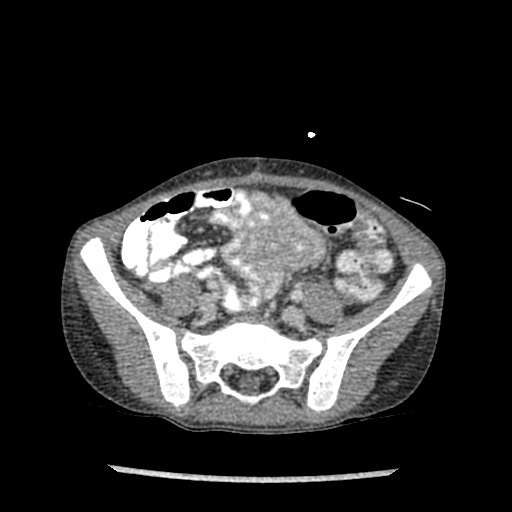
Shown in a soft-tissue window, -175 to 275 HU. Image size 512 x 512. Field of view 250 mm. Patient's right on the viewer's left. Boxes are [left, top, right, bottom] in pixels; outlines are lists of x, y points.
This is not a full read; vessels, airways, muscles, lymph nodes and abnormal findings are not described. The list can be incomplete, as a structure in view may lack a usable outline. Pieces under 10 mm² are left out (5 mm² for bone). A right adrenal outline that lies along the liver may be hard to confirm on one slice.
Transverse CT slice, 6 y, boy, IV and oral contrast given.
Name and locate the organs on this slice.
| Organ or tissue | Where |
|---|---|
| Small bowel | outline 239,190 263,192 285,199 303,225 327,241 323,255 314,265 288,273 275,294 262,304 249,310 230,311 224,308 220,294 193,273 178,273 164,283 148,284 124,267 121,261 124,246 135,238 145,237 155,224 163,221 176,222 179,232 195,242 214,247 230,242 233,232 214,223 210,213 231,205 |
| Large bowel | outline 219,186 232,186 235,188 235,193 230,204 204,207 177,218 166,217 158,219 142,235 123,241 122,237 126,228 152,204 180,192; outline 318,189 332,190 354,199 371,211 387,231 393,266 383,277 384,290 371,302 344,299 336,288 335,261 339,253 351,245 350,239 336,239 316,229 303,219 292,203 293,196 |
| Bone | outline 93,238 98,238 101,242 114,279 129,302 148,319 169,328 175,334 177,353 188,373 189,396 185,403 176,406 166,400 161,391 155,363 144,331 133,315 108,292 103,291 103,286 83,260 80,252; outline 241,322 262,324 291,340 301,342 314,338 321,344 320,353 305,366 297,387 279,387 268,397 251,403 232,394 225,394 217,381 203,383 197,379 195,361 182,348 181,341 185,333 206,336 with a hole 228,362 247,369 271,365 279,372 280,379 270,392 257,397 242,396 224,386 218,376 220,368; outline 416,264 420,264 425,270 431,281 430,285 382,319 357,341 345,364 335,401 324,410 318,411 311,408 307,404 309,380 325,355 328,339 360,329 378,317 396,298 |
| Body surface (skin) | outline 238,156 297,160 333,172 402,214 437,247 445,267 437,343 423,378 398,405 365,419 319,431 273,435 194,431 133,413 109,401 95,391 78,370 66,344 60,311 64,262 76,231 93,218 134,200 191,168 |